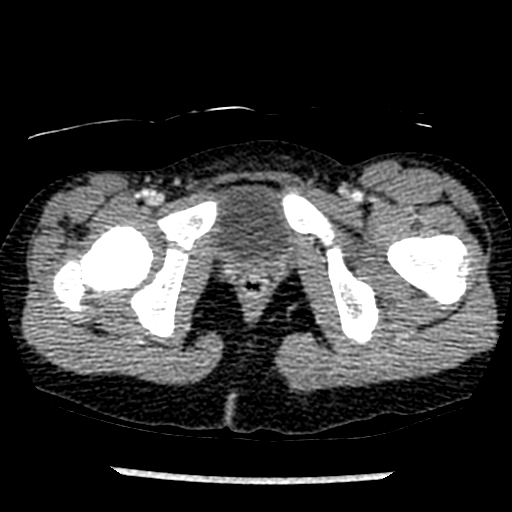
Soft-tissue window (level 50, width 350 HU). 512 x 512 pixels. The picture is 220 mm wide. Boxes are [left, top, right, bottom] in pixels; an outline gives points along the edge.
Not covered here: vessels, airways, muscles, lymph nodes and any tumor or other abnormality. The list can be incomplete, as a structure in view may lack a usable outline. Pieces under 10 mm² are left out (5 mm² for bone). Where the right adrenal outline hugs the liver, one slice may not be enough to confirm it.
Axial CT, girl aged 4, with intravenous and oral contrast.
On this slice:
Urinary bladder: outline 244,187 264,187 275,196 288,238 287,245 281,252 255,258 232,259 222,251 217,199 228,190; 8.1 cm². Rectum: [238, 269, 272, 307]; 1.7 cm². Right proximal femur at outline 119,225 133,226 145,236 153,254 147,276 139,283 121,289 86,289 78,308 68,307 54,290 55,275 65,263 77,258 100,235; 9.1 cm². The left proximal femur is at outline 443,235 452,235 461,241 469,263 465,288 459,298 449,304 441,303 405,279 392,266 387,256 391,245 400,240; 7.5 cm². Other bones at [89, 291, 101, 297]; outline 168,249 180,250 182,253 187,254 187,261 174,309 173,324 175,327 170,335 159,336 151,333 143,326 130,302 137,292 154,280 156,274 164,265; outline 209,201 215,204 215,217 213,223 206,232 193,241 192,246 189,249 179,245 175,240 169,240 166,237 166,233 158,224 159,220 170,214; outline 292,194 302,197 308,201 325,218 333,234 331,243 327,244 315,233 299,232 290,225 284,210 284,199; outline 335,247 342,254 342,262 351,275 359,282 367,284 374,293 373,298 375,307 378,310 378,317 374,328 370,332 372,335 362,343 352,337 348,337 342,329 328,274 327,251. Skin surface: outline 259,139 284,140 347,161 391,152 430,153 462,165 487,186 510,216 511,271 507,299 510,304 489,359 473,388 460,400 425,413 379,417 306,435 189,430 136,424 91,411 43,390 23,361 1,303 4,299 0,272 1,236 30,199 50,183 75,173 154,168 216,146.